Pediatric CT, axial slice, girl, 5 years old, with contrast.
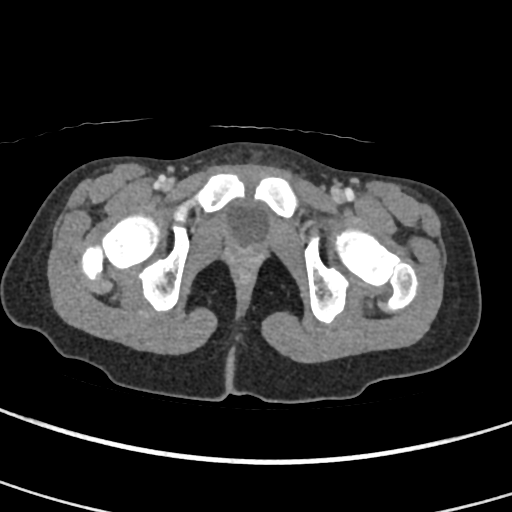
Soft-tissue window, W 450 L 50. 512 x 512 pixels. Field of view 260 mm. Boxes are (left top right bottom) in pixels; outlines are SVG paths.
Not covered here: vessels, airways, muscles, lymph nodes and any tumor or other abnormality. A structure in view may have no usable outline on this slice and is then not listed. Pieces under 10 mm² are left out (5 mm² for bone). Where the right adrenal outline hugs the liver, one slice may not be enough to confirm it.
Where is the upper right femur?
Outline M134 214L149 216L159 225L160 238L155 251L145 260L124 269L116 267L105 257L100 277L96 280L89 279L81 265V258L86 249L99 244L103 237L121 220Z; area 7.9 cm².
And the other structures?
- Bladder: outline M236 199L259 202L266 207L269 215V228L264 242L260 245L242 250L234 247L228 241L223 228V213L226 206Z; area 5.1 cm²
- Rectum: outline M244 259L251 260L255 264L256 277L253 283L243 292L240 286L234 280L232 275V266L236 261Z; area 1.6 cm²
- Upper left femur: outline M351 230H361L369 234L390 252L413 267L418 286L415 295L407 305L399 308L390 307L387 303V299L392 294V286L389 281L381 286L371 285L355 275L341 261L337 243L344 234Z; area 8.8 cm²
- Remaining bones: outline M174 226L184 228L189 243L188 251L182 271L177 301L167 310H157L145 297L142 280L139 275L148 266L160 259L166 258L173 250L175 243Z; (176 207 185 220); outline M218 174L235 175L243 184V196H236L232 198L219 209L214 211H206L198 201L196 196L205 186L209 179L212 176Z; outline M268 177L281 178L288 184L292 191L295 197L296 205L292 214L289 217H285L278 214L264 200L257 199L254 196L256 188L260 182Z; outline M313 238L318 239V255L324 266L329 269L333 268L340 273L348 283L345 288L343 309L328 323L318 319L314 315L310 303L305 250Z
- Body surface (skin): outline M236 141L277 144L336 168L408 178L431 186L448 198L469 233L480 283L479 322L466 348L438 369L383 381L348 399L301 404L269 403L249 397L199 401L118 385L90 365L63 355L42 336L1 313V268L46 197L70 172L102 158H178Z